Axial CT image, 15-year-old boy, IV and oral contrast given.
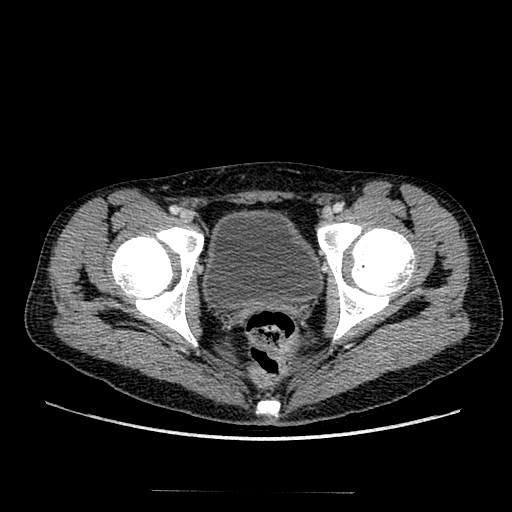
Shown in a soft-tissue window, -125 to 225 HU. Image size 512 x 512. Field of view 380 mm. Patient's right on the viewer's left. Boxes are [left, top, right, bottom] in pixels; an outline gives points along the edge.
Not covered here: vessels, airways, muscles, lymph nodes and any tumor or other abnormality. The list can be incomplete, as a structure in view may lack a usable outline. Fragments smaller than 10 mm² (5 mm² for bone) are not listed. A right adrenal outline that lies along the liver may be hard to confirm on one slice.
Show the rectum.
Outline 270,309 284,310 297,320 300,329 300,343 295,361 284,380 275,387 266,388 256,382 247,365 245,323 252,312.
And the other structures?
- Right femoral head: outline 140,236 149,237 161,246 168,258 171,271 169,281 158,292 143,297 124,291 117,284 112,271 113,257 118,248 126,241
- Urinary bladder: outline 248,210 277,212 294,226 317,256 323,280 323,288 317,295 302,302 269,302 227,309 208,304 203,294 203,280 214,226 227,214
- Left femoral head: outline 375,229 389,229 399,233 408,241 414,255 413,270 409,279 400,288 386,294 377,294 362,288 352,274 355,261 354,248 357,242 367,232
- Other bones: outline 171,227 189,229 203,236 203,245 196,258 186,288 184,303 187,325 196,345 173,328 143,314 135,304 139,297 150,299 153,296 157,297 172,291 181,279 180,255 156,234; [257, 400, 279, 415]; outline 345,222 358,225 361,229 342,252 342,279 348,286 357,288 361,292 371,295 386,295 389,298 386,306 359,321 338,338 334,338 339,322 340,297 326,254 320,247 317,231 326,225
- Skin surface: outline 253,162 293,162 334,170 408,176 429,182 448,193 471,220 499,291 501,325 491,347 454,373 397,403 292,431 273,431 222,425 144,403 75,370 31,339 24,314 40,252 51,225 72,202 120,182